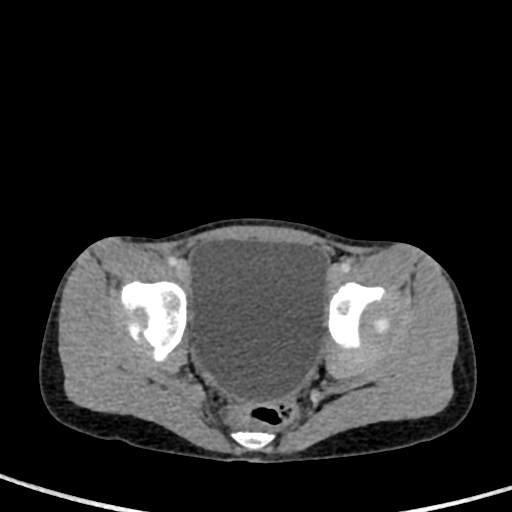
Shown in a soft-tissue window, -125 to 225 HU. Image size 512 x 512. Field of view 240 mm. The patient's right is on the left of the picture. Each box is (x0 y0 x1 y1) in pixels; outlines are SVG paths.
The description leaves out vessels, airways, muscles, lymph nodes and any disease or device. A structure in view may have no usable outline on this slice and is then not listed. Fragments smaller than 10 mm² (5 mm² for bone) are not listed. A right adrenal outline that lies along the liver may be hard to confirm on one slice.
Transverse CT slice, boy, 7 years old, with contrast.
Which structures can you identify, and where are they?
- Urinary bladder: outline M222 237L301 241L322 248L329 256L326 332L319 359L306 381L280 399L259 404L239 401L213 385L194 358L190 333L188 256L197 244Z; 44.5 cm²
- Rectum: (219 400 296 430); 4.0 cm²
- Left femoral head: (375 318 389 334)
- Other bones: outline M135 281L148 284L169 282L179 287L185 297L186 317L183 332L175 346L160 360L154 357L155 348L144 335L149 320L145 307L137 305L130 308L122 301V290Z; (130 325 139 339); (232 432 273 447); outline M348 283H354L364 287H380L383 289L381 297L368 302L359 314L357 325L359 344L349 347L336 341L329 328L330 303L332 298L341 287Z
- Skin surface: outline M233 218L286 220L353 238L401 242L433 258L459 292L473 341L476 387L471 406L463 419L443 435L410 447L288 463L215 461L161 453L92 437L60 422L42 397L39 359L54 295L73 261L89 246L105 238L162 236Z